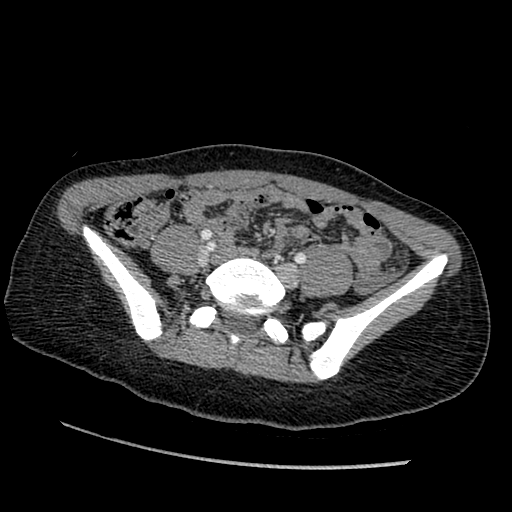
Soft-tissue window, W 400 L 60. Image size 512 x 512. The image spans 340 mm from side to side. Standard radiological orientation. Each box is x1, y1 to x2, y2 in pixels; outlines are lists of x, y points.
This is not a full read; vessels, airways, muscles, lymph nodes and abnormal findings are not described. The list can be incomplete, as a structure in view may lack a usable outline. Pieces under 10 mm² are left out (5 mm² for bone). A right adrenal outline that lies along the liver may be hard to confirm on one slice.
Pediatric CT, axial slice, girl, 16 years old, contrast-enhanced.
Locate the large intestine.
Outline [140, 193, 147, 194, 158, 202, 165, 203, 168, 206, 169, 216, 165, 225, 143, 247, 129, 248, 115, 242, 105, 231, 103, 214, 105, 209, 113, 202]; x1=290 y1=225 x2=320 y2=244; outline [333, 242, 355, 248, 368, 255, 378, 265, 377, 273, 370, 278, 362, 279, 360, 277, 354, 261, 349, 254, 343, 250, 333, 249, 330, 246, 330, 244]; 16.9 cm².
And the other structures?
- Small intestine: outline [269, 183, 289, 194, 315, 200, 327, 207, 352, 205, 373, 215, 381, 224, 382, 235, 392, 245, 391, 253, 379, 262, 356, 246, 353, 241, 359, 231, 342, 213, 319, 228, 300, 210, 272, 202, 257, 209, 249, 224, 238, 229, 234, 236, 244, 247, 270, 249, 275, 239, 273, 220, 286, 218, 289, 223, 282, 250, 270, 258, 256, 257, 234, 246, 216, 243, 207, 227, 195, 226, 188, 220, 177, 199, 162, 196, 162, 192, 172, 186, 235, 191]; 31.8 cm²
- Bones: outline [84, 227, 91, 230, 100, 238, 130, 275, 154, 300, 161, 331, 158, 336, 145, 339, 136, 331, 125, 294, 109, 268, 89, 245, 83, 234]; x1=190 y1=306 x2=216 y2=327; outline [237, 258, 252, 259, 267, 267, 284, 287, 282, 298, 274, 305, 266, 307, 257, 298, 257, 294, 249, 295, 243, 293, 243, 297, 240, 295, 235, 299, 237, 303, 233, 306, 231, 303, 220, 301, 212, 293, 206, 283, 206, 279, 222, 264]; x1=231 y1=335 x2=238 y2=342; x1=242 y1=308 x2=266 y2=314; x1=263 y1=318 x2=287 y2=342; x1=302 y1=322 x2=325 y2=340; outline [440, 255, 445, 255, 447, 259, 441, 272, 392, 302, 378, 314, 356, 338, 336, 373, 326, 378, 319, 378, 315, 374, 310, 365, 311, 356, 328, 339, 338, 319, 354, 316, 373, 307, 407, 283, 424, 266]
- Skin surface: outline [212, 144, 247, 144, 329, 156, 449, 216, 473, 248, 489, 309, 487, 352, 473, 381, 455, 397, 416, 413, 347, 427, 285, 431, 263, 425, 201, 419, 150, 403, 119, 385, 97, 379, 20, 343, 10, 325, 4, 294, 16, 249, 49, 189, 64, 175, 81, 166, 157, 156]